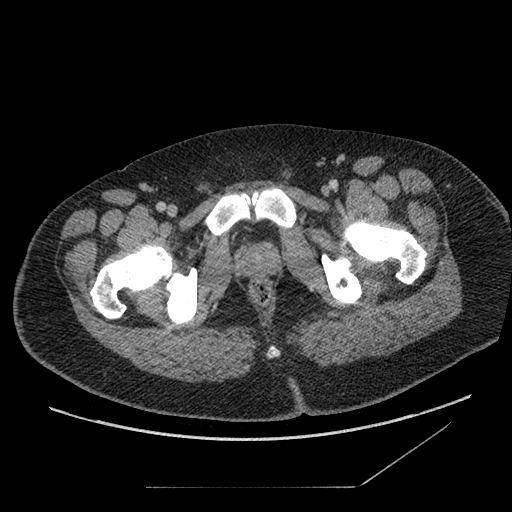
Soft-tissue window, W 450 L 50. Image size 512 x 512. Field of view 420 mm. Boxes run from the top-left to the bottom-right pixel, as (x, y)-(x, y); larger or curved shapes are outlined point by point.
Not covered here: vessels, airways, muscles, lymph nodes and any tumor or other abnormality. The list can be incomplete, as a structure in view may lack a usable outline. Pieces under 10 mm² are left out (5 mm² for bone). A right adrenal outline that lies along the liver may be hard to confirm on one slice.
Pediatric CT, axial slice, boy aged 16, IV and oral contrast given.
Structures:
Rectum at (250, 277)-(274, 306). Prostate gland: (236, 241)-(279, 275). Upper right femur: outline (148, 246) (162, 247) (171, 258) (171, 264) (148, 287) (142, 289) (120, 287) (116, 291) (117, 298) (126, 307) (119, 317) (115, 319) (107, 318) (94, 305) (91, 296) (100, 270) (104, 266). Upper left femur at outline (355, 222) (364, 222) (387, 229) (407, 232) (424, 252) (424, 265) (418, 276) (410, 284) (404, 284) (395, 277) (401, 268) (400, 261) (396, 257) (390, 256) (382, 260) (371, 260) (360, 254) (345, 239) (348, 228). Remaining bones at (163, 268)-(197, 323); outline (272, 189) (282, 191) (292, 203) (295, 211) (295, 220) (291, 226) (280, 225) (267, 217) (258, 217) (254, 205) (250, 203) (248, 206) (249, 215) (238, 219) (223, 232) (215, 234) (209, 228) (207, 218) (223, 197) (234, 194) (245, 194) (250, 197) (254, 193) (261, 193); (322, 256)-(361, 303). Body surface (skin) at outline (279, 123) (360, 130) (424, 142) (449, 153) (483, 181) (509, 217) (511, 239) (510, 290) (499, 332) (490, 345) (379, 403) (344, 413) (304, 415) (264, 423) (225, 423) (133, 409) (79, 389) (42, 366) (26, 351) (14, 324) (14, 286) (33, 234) (59, 203) (101, 176) (171, 144) (227, 128).